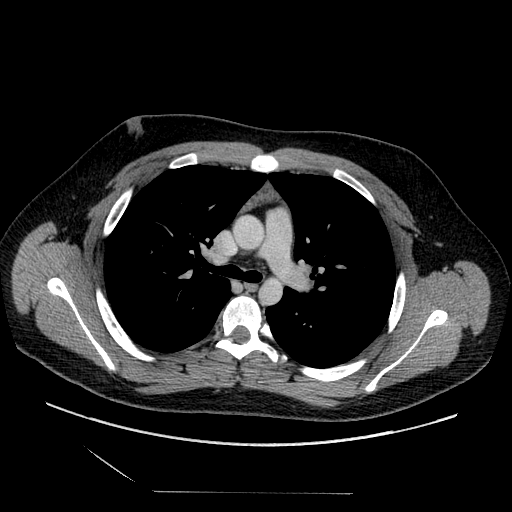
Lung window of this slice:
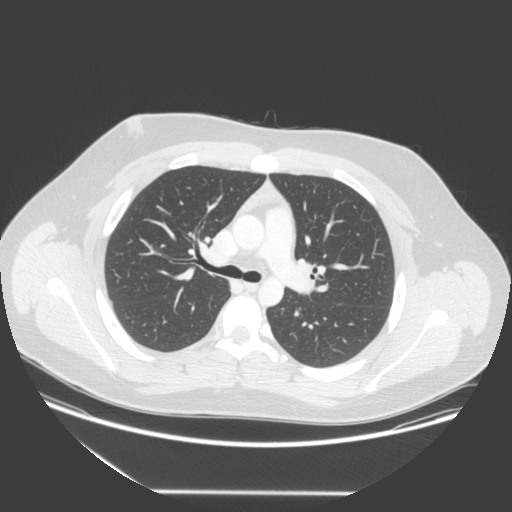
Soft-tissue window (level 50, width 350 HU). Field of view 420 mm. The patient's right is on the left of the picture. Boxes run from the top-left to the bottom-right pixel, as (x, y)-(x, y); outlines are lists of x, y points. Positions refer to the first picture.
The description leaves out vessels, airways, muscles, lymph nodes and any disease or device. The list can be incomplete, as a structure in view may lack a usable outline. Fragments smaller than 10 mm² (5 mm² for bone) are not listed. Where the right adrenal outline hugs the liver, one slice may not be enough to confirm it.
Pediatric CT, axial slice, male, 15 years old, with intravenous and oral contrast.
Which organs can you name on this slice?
Right lung, spinal canal, thymus, esophagus and left lung.
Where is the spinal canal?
At (231, 326)-(249, 344).
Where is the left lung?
Outline (274, 172) (326, 176) (342, 182) (377, 211) (387, 231) (394, 269) (393, 295) (387, 318) (379, 332) (358, 353) (341, 363) (313, 367) (297, 361) (276, 340) (266, 317) (267, 308) (282, 299) (285, 288) (298, 294) (309, 294) (313, 290) (324, 292) (328, 288) (327, 284) (316, 286) (312, 277) (324, 274) (326, 268) (323, 265) (316, 268) (315, 263) (294, 256) (294, 218) (290, 205) (270, 180) (269, 176) with a hole (330, 221) (332, 224) (326, 234) (325, 227) with a hole (335, 263) (342, 263) (348, 268) (338, 270) (333, 267).
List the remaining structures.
Right lung: outline (185, 166) (213, 166) (265, 175) (261, 186) (243, 202) (222, 229) (211, 239) (206, 236) (197, 240) (200, 256) (208, 264) (236, 266) (242, 272) (253, 270) (260, 274) (260, 279) (246, 281) (228, 277) (231, 294) (207, 333) (182, 349) (158, 351) (135, 341) (118, 320) (106, 289) (104, 256) (110, 235) (136, 195) (161, 174) with a hole (161, 223) (169, 229) (174, 235) (173, 237) (160, 225) with a hole (189, 249) (194, 250) (195, 258) (187, 252) with a hole (190, 267) (194, 272) (188, 280) (176, 278)
Thymus: outline (266, 180) (270, 183) (284, 203) (277, 199) (270, 199) (258, 203) (241, 213) (235, 215)
Esophagus: (244, 283)-(258, 291)
Bones: outline (55, 277) (58, 278) (65, 286) (79, 317) (92, 337) (108, 356) (113, 365) (112, 369) (106, 364) (102, 356) (88, 337) (70, 304) (64, 298) (52, 293) (49, 290) (47, 283) (49, 280); outline (98, 290) (109, 307) (115, 320) (133, 346) (139, 352) (150, 357) (151, 359) (142, 359) (133, 355) (124, 349) (114, 339) (102, 318) (98, 306) (96, 293); outline (127, 188) (131, 188) (131, 194) (129, 196) (127, 204) (113, 228) (108, 233) (105, 233) (104, 228) (106, 220) (112, 208); (168, 154)-(196, 167); outline (240, 296) (250, 298) (256, 303) (260, 316) (257, 336) (261, 342) (268, 346) (268, 349) (271, 352) (275, 352) (277, 355) (275, 361) (267, 353) (258, 349) (252, 350) (238, 358) (227, 350) (216, 345) (220, 340) (229, 340) (233, 344) (241, 345) (247, 343) (250, 339) (249, 330) (244, 325) (240, 324) (238, 324) (227, 335) (224, 333) (224, 312) (230, 302); (252, 156)-(277, 171); (261, 325)-(270, 336); outline (359, 361) (363, 361) (363, 363) (358, 369) (343, 377) (330, 381) (324, 381) (311, 377) (304, 373) (303, 371) (305, 368) (326, 370) (353, 364); outline (336, 170) (351, 172) (356, 180) (369, 192) (373, 201) (371, 201) (348, 183) (335, 177) (334, 172); outline (418, 338) (419, 339) (416, 344) (410, 351) (398, 363) (381, 375) (377, 380) (375, 387) (369, 391) (367, 390) (366, 387) (376, 376) (383, 369) (397, 361) (414, 344); outline (401, 272) (404, 273) (405, 283) (405, 296) (403, 307) (399, 318) (393, 328) (390, 330) (390, 312) (394, 301) (394, 293) (398, 277); outline (435, 310) (444, 311) (447, 314) (446, 320) (442, 324) (433, 325) (429, 327) (420, 336) (427, 319)
Skin surface: outline (147, 114) (198, 114) (272, 130) (346, 132) (388, 142) (414, 153) (436, 174) (469, 219) (488, 238) (509, 274) (510, 290) (503, 318) (485, 365) (456, 388) (394, 415) (356, 423) (308, 423) (239, 414) (154, 413) (134, 409) (102, 399) (56, 376) (27, 356) (16, 343) (2, 295) (1, 235) (39, 192) (95, 142) (125, 120)